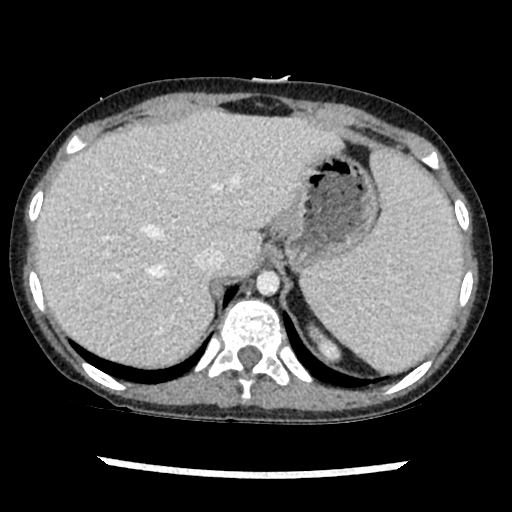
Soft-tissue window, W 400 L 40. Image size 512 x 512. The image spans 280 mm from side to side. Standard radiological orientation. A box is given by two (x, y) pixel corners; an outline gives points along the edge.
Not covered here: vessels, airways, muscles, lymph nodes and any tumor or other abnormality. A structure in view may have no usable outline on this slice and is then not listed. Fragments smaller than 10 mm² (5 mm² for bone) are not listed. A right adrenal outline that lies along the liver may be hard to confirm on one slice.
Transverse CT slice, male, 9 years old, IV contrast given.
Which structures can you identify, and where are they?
| Organ or tissue | Where |
|---|---|
| Spinal canal | (237, 345)-(262, 367) |
| Right lung | outline (77, 346) (106, 362) (111, 362) (119, 366) (125, 366) (136, 370) (144, 370) (147, 372) (167, 370) (185, 362) (198, 352) (199, 355) (195, 362) (188, 369) (175, 377) (166, 379) (164, 381) (158, 381) (156, 383) (145, 383) (142, 381) (127, 379) (125, 377) (119, 377) (117, 375) (107, 373) (99, 369) (95, 365) (87, 361) (77, 351); (225, 289)-(234, 300) |
| Left lung | outline (287, 318) (290, 320) (297, 337) (305, 349) (318, 362) (320, 362) (326, 368) (338, 374) (342, 374) (344, 376) (364, 382) (362, 384) (357, 385) (339, 385) (337, 383) (325, 381) (317, 377) (300, 360) (298, 354) (294, 350) (292, 342) (288, 336) (288, 332) (286, 330) (285, 320) |
| Esophagus | outline (283, 214) (293, 214) (297, 219) (297, 225) (280, 242) (274, 257) (271, 260) (267, 260) (263, 254) (263, 250) (268, 236) (269, 227) (275, 219) |
| Liver | outline (202, 111) (296, 117) (332, 130) (344, 144) (313, 158) (306, 166) (289, 209) (260, 228) (261, 242) (251, 267) (241, 275) (220, 276) (209, 282) (213, 315) (188, 353) (158, 367) (134, 366) (104, 357) (70, 336) (53, 317) (46, 303) (35, 253) (36, 226) (44, 200) (61, 165) (99, 137) (123, 127) (160, 124) |
| Spleen | outline (375, 149) (393, 151) (431, 176) (448, 199) (463, 239) (459, 296) (449, 326) (424, 358) (394, 373) (381, 371) (334, 335) (309, 304) (299, 282) (299, 276) (305, 269) (356, 247) (378, 221) (382, 199) (369, 164) (369, 155) |
| Stomach | outline (332, 151) (348, 156) (369, 174) (378, 199) (377, 213) (369, 231) (352, 248) (295, 270) (286, 248) (287, 238) (300, 222) (291, 209) (292, 202) (309, 164) |
| Left kidney | outline (310, 322) (312, 322) (323, 334) (339, 347) (341, 351) (341, 358) (338, 361) (329, 361) (319, 353) (307, 331) (306, 327) |
| Bones | (29, 192)-(42, 220); (29, 272)-(43, 309); (67, 136)-(84, 153); outline (83, 364) (88, 364) (108, 375) (121, 384) (124, 387) (123, 389) (114, 389) (96, 381) (86, 372) (83, 367); (196, 338)-(219, 370); outline (244, 301) (261, 302) (270, 307) (277, 316) (278, 331) (281, 337) (275, 356) (287, 374) (288, 380) (285, 384) (278, 383) (265, 372) (255, 373) (253, 371) (263, 355) (255, 345) (250, 343) (240, 347) (237, 351) (237, 358) (242, 365) (240, 370) (229, 368) (217, 375) (209, 375) (211, 367) (225, 348) (222, 329) (226, 318) (236, 304); (240, 380)-(251, 397); outline (285, 347) (287, 347) (291, 351) (294, 357) (309, 376) (310, 381) (308, 382) (300, 379) (284, 362) (280, 355) (280, 352); outline (426, 362) (430, 363) (429, 367) (418, 379) (397, 391) (387, 393) (387, 391) (390, 388); (422, 152)-(437, 167); (455, 200)-(468, 229); (460, 272)-(472, 305) |
| Skin surface | outline (200, 76) (286, 78) (361, 90) (412, 111) (449, 147) (481, 202) (491, 241) (492, 275) (488, 300) (475, 333) (448, 373) (425, 395) (393, 413) (341, 423) (276, 424) (176, 419) (145, 415) (107, 402) (62, 374) (42, 351) (19, 309) (10, 276) (12, 219) (30, 171) (56, 136) (98, 100) (145, 82) |